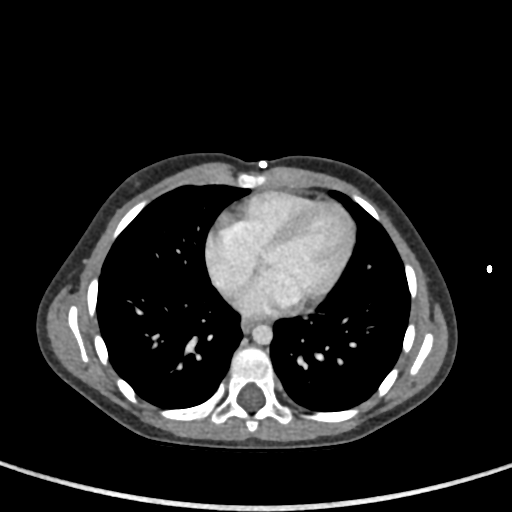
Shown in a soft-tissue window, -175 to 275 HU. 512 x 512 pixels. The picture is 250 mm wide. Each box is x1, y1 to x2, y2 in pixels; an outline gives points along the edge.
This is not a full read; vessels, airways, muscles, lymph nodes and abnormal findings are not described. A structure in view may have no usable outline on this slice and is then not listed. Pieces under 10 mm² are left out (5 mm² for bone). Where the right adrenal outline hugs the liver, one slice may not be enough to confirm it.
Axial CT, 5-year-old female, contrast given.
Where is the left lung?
Outline [335, 194, 346, 196, 361, 207, 386, 232, 403, 265, 409, 293, 409, 314, 401, 349, 377, 388, 351, 407, 321, 411, 301, 405, 288, 394, 274, 369, 270, 345, 277, 321, 300, 318, 313, 323, 312, 316, 338, 283, 352, 257, 358, 226] with a hole [315, 350, 324, 354, 323, 362, 313, 357] with a hole [299, 354, 309, 364, 306, 370, 295, 362]; about 37.8 cm² on this slice.
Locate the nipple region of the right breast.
At x1=130 y1=175 x2=140 y2=186.
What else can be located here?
Spinal canal: x1=237 y1=383 x2=265 y2=410
Right lung: outline [183, 186, 229, 186, 246, 191, 217, 214, 203, 243, 203, 261, 209, 283, 239, 317, 241, 338, 231, 353, 227, 370, 204, 401, 188, 407, 161, 407, 138, 394, 114, 368, 98, 320, 98, 286, 102, 267, 116, 239, 149, 204] with a hole [127, 299, 130, 299, 146, 314, 144, 316, 136, 315, 133, 306, 126, 301] with a hole [145, 331, 150, 334, 158, 331, 165, 341, 151, 351, 151, 342, 143, 335] with a hole [194, 334, 200, 337, 196, 350, 202, 355, 202, 360, 197, 362, 192, 355, 187, 356, 184, 368, 171, 374, 169, 371, 181, 358, 185, 343]; about 52.1 cm² on this slice
Heart: outline [264, 190, 319, 192, 342, 206, 353, 221, 354, 240, 343, 268, 322, 299, 305, 313, 276, 318, 242, 313, 226, 300, 210, 278, 205, 253, 210, 230, 233, 203]; about 36.1 cm² on this slice
Esophagus: x1=242 y1=317 x2=257 y2=330
Skeleton: outline [73, 307, 77, 311, 77, 327, 86, 356, 85, 359, 82, 356, 82, 351, 78, 341, 68, 322, 68, 315, 71, 308]; x1=88 y1=281 x2=97 y2=312; x1=95 y1=337 x2=107 y2=361; outline [138, 204, 142, 204, 142, 207, 137, 214, 119, 232, 116, 233, 116, 229, 123, 217]; x1=118 y1=381 x2=134 y2=400; outline [242, 351, 261, 352, 266, 356, 271, 368, 274, 396, 290, 415, 287, 422, 282, 423, 271, 416, 259, 419, 256, 416, 266, 403, 266, 399, 263, 390, 253, 381, 245, 383, 235, 399, 244, 411, 244, 417, 230, 415, 223, 421, 216, 422, 208, 415, 194, 419, 172, 419, 164, 414, 169, 410, 198, 406, 210, 399, 221, 387, 223, 388, 222, 394, 214, 405, 218, 407, 222, 402, 225, 402, 229, 395, 234, 360]; x1=240 y1=175 x2=263 y2=187; x1=246 y1=421 x2=257 y2=431; x1=314 y1=410 x2=354 y2=421; x1=356 y1=197 x2=376 y2=215; x1=380 y1=371 x2=396 y2=393; x1=404 y1=327 x2=413 y2=349; x1=406 y1=267 x2=415 y2=293; x1=411 y1=335 x2=432 y2=372
Outer skin contour: outline [191, 153, 220, 153, 247, 160, 299, 155, 322, 157, 357, 168, 375, 180, 419, 234, 451, 298, 457, 329, 456, 350, 451, 367, 437, 389, 410, 411, 345, 445, 310, 451, 234, 452, 172, 447, 146, 439, 114, 420, 65, 382, 49, 365, 38, 342, 37, 314, 46, 289, 100, 207, 121, 183, 151, 164]